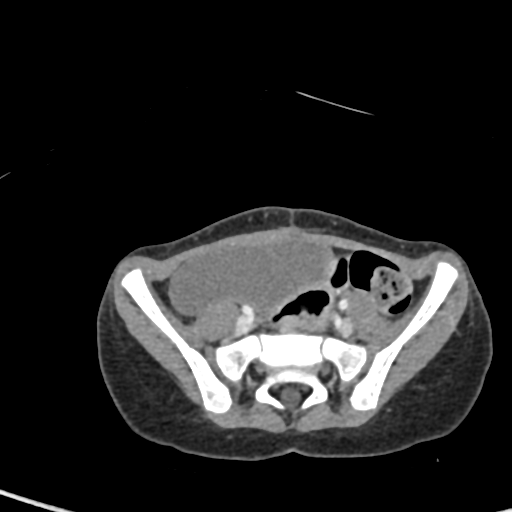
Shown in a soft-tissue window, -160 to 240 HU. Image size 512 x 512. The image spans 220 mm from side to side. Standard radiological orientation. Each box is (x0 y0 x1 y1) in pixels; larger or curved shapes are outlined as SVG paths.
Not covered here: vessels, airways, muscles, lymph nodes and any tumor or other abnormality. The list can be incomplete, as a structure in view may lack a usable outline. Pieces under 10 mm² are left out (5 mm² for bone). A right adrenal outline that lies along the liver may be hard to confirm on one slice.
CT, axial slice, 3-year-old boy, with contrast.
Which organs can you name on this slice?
Urinary bladder and large intestine.
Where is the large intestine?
Outline M359 248L386 256L408 274L413 285V299L404 313L398 316L383 315L365 294L347 286L335 297L329 319L322 330L304 331L268 323V314L295 293L304 289L324 288L329 281L332 261L337 256Z.
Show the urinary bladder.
Outline M276 239H305L324 245L330 253L327 283L321 287L298 289L263 312L245 301L228 298L187 315L170 301L168 287L171 277L192 256L223 246Z.
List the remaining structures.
Bones: outline M136 269L140 270L149 293L169 324L206 361L215 377L226 387L231 403L225 411L215 412L206 408L192 369L177 345L145 313L122 285L124 277Z; outline M263 334L321 337V351L324 341L332 338L363 348L365 361L352 378L344 380L338 366L323 355L319 364L312 369L313 375L326 390V398L303 407L313 387L298 380H277L267 388V393L282 406L276 407L256 398V391L268 381V365L259 357L252 358L236 380L224 374L216 359L219 348L248 336L259 339Z; outline M440 262L449 264L454 268L457 272L456 278L432 315L399 349L385 375L375 407L356 409L350 399L355 387L367 375L376 354L390 345L416 315L430 291Z
Skin surface: outline M272 206L320 210L392 236L436 242L453 250L464 261L487 311L492 352L480 392L456 428L439 438L380 456L317 458L288 455L259 461H229L199 457L154 443L127 425L110 397L97 352L98 311L112 272L123 258L139 248L179 238L239 212Z